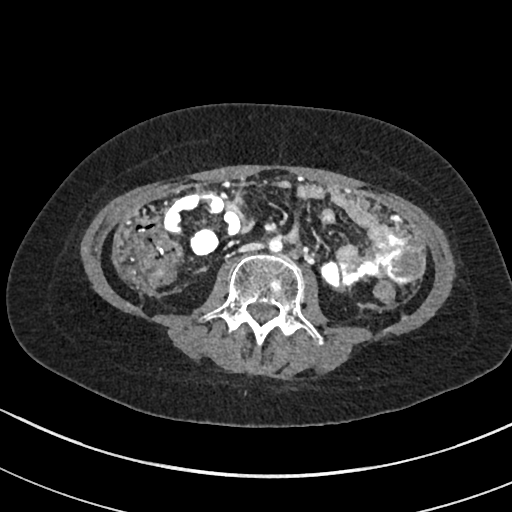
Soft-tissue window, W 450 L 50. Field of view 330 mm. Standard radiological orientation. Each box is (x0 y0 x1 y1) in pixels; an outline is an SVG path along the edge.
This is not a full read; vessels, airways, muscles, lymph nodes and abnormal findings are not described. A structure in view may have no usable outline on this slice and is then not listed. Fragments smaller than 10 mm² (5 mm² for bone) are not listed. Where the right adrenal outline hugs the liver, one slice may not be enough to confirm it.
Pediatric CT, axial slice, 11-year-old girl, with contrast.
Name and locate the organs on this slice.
[{"structure": "small bowel", "location": ["outline M202 191L214 192L224 200H228L237 205L247 218L254 221V227L249 232L242 235H228L227 225L223 221L222 215L220 213L210 214L200 205L192 210H185L180 213L182 217L180 224L182 229L181 233L173 234L168 232L163 223L164 215L168 207L183 196Z", "outline M202 228H210L215 232L218 239V245L212 252L207 255L199 256L191 251L190 239L195 232Z", "(273 180 290 188)", "(283 222 298 244)", "outline M302 184L336 187L382 224L407 238L425 256L423 274L418 279L401 285L388 277L370 276L356 281L345 291L332 288L321 277L320 266L325 261L334 259L336 252L346 244L354 245L362 255L370 241L369 237L341 207L330 200L328 193L322 199L297 197L296 189Z", "(320 209 335 223)"], "area": "area 36.5 cm²"},
{"structure": "large bowel", "location": ["outline M140 218L157 219L165 233L181 247L182 262L176 268L175 278L161 287L154 288L147 282L137 262L133 243V225Z", "outline M381 280H388L395 289V297L391 303H385L379 300L373 293L375 285Z"], "area": "area 12.2 cm²"},
{"structure": "bone", "location": ["outline M248 256H274L296 270L302 281L300 312L316 334L309 335L303 328H298L287 335L275 326L259 343L247 322L230 329L222 317H206L226 301L234 269Z with a hole M257 300H269L278 308V315L262 325L258 324L246 310L250 303Z"]},
{"structure": "body surface (skin)", "location": ["outline M229 102L308 106L368 116L413 134L442 156L474 195L510 269V355L489 373L399 411L350 423L280 428L227 427L148 415L88 391L36 362L12 331L6 307V288L16 252L40 211L87 156L122 131L175 110Z"]}]